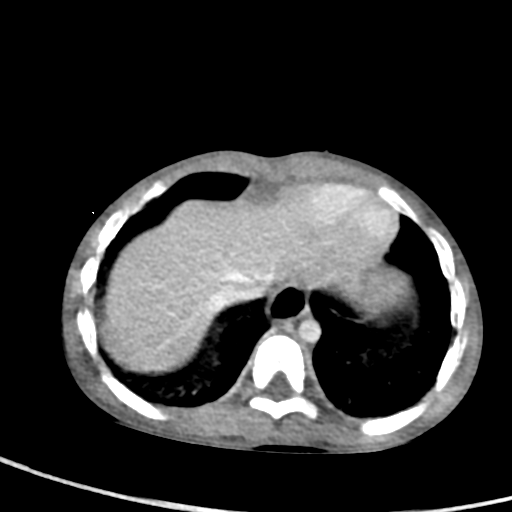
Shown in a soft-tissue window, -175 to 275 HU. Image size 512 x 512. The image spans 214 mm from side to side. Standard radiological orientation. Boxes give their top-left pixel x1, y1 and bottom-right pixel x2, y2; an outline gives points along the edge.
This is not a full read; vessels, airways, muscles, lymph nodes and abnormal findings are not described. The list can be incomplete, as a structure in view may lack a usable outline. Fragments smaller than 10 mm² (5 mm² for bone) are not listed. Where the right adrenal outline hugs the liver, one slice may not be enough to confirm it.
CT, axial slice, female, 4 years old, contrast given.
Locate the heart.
Outline [309, 180, 334, 180, 365, 188, 397, 214, 396, 233, 372, 265, 362, 269, 339, 266, 300, 235, 274, 208, 272, 197, 277, 187].
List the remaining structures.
- Liver: outline [189, 200, 265, 204, 339, 268, 362, 271, 382, 260, 405, 274, 411, 282, 409, 302, 393, 314, 371, 319, 329, 289, 305, 287, 295, 281, 281, 282, 262, 295, 219, 309, 192, 356, 177, 369, 161, 373, 126, 369, 109, 354, 99, 336, 109, 274, 128, 243, 165, 222, 177, 206]
- Right lung: outline [208, 172, 239, 176, 246, 181, 246, 184, 231, 199, 199, 197, 185, 199, 170, 209, 157, 223, 134, 234, 117, 249, 111, 249, 112, 242, 132, 217, 180, 180, 192, 174]; outline [256, 308, 262, 310, 267, 327, 255, 342, 244, 365, 227, 390, 215, 399, 198, 405, 175, 405, 171, 403, 187, 394, 194, 395, 199, 390, 208, 375, 221, 363, 221, 338, 229, 322]
- Esophagus: outline [285, 284, 298, 285, 303, 287, 307, 291, 307, 309, 305, 313, 296, 320, 286, 322, 271, 322, 268, 319, 266, 313, 267, 302, 273, 292, 277, 288]
- Vertebral canal: x1=267 y1=372 x2=292 y2=401
- Left lung: outline [402, 217, 408, 218, 423, 233, 435, 251, 449, 294, 449, 340, 433, 381, 410, 405, 384, 415, 353, 415, 328, 397, 316, 374, 314, 349, 323, 333, 318, 315, 324, 308, 348, 325, 343, 362, 346, 366, 358, 364, 367, 370, 402, 354, 420, 336, 430, 332, 424, 327, 424, 305, 414, 276, 390, 258, 402, 227]
- Bone: x1=77 y1=310 x2=95 y2=355; outline [157, 182, 160, 182, 165, 188, 159, 194, 145, 200, 135, 211, 127, 215, 114, 236, 99, 254, 95, 279, 87, 291, 84, 293, 82, 291, 80, 281, 80, 273, 86, 262, 90, 258, 95, 258, 98, 255, 96, 251, 98, 246, 97, 237, 107, 220, 118, 211, 123, 211, 127, 207, 131, 209, 138, 205, 142, 196]; outline [106, 373, 109, 374, 129, 391, 157, 409, 165, 416, 165, 418, 154, 419, 148, 417, 120, 400, 102, 379, 103, 374]; outline [296, 396, 304, 399, 315, 408, 316, 414, 314, 417, 310, 417, 301, 411, 292, 411, 285, 413, 278, 418, 275, 418, 269, 413, 253, 408, 250, 405, 250, 401, 255, 397, 263, 397, 270, 399, 274, 402, 280, 402]; outline [273, 335, 284, 335, 292, 339, 300, 347, 304, 371, 302, 381, 303, 388, 300, 392, 297, 392, 292, 387, 285, 373, 281, 370, 275, 372, 262, 388, 258, 388, 254, 383, 253, 361, 258, 346, 266, 336]; outline [421, 404, 426, 405, 424, 410, 417, 417, 392, 432, 387, 434, 369, 436, 362, 431, 362, 425, 369, 420, 386, 418, 400, 412, 409, 410]; outline [384, 186, 394, 191, 406, 203, 415, 214, 417, 221, 406, 213, 394, 209, 379, 195, 379, 189]; outline [431, 229, 437, 232, 447, 242, 453, 258, 453, 275, 461, 284, 464, 292, 466, 304, 464, 318, 460, 328, 454, 325, 451, 319, 451, 287, 454, 283, 444, 274, 442, 270, 440, 258, 431, 238]; outline [458, 336, 460, 343, 462, 342, 462, 339, 465, 336, 465, 345, 458, 359, 458, 363, 445, 385, 439, 391, 437, 391, 436, 384, 438, 381, 438, 374, 442, 366, 442, 363, 446, 354, 452, 347]
- Body surface (skin): outline [226, 150, 268, 155, 326, 151, 354, 158, 384, 171, 407, 186, 446, 227, 473, 278, 481, 308, 483, 337, 479, 362, 469, 388, 458, 404, 428, 431, 396, 447, 361, 453, 328, 453, 275, 445, 260, 445, 250, 450, 224, 448, 167, 439, 130, 428, 100, 409, 79, 387, 62, 349, 59, 315, 68, 267, 82, 238, 99, 215, 139, 180, 187, 158]